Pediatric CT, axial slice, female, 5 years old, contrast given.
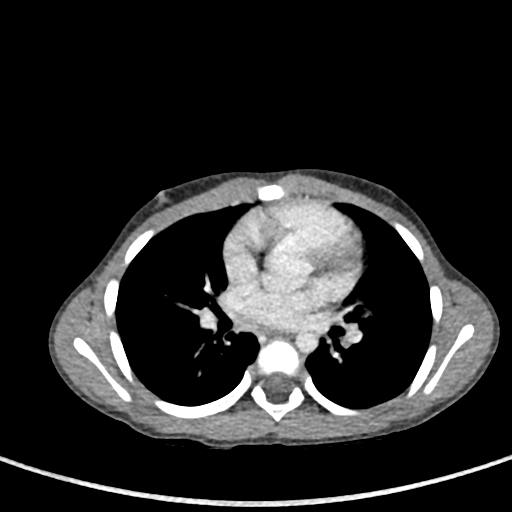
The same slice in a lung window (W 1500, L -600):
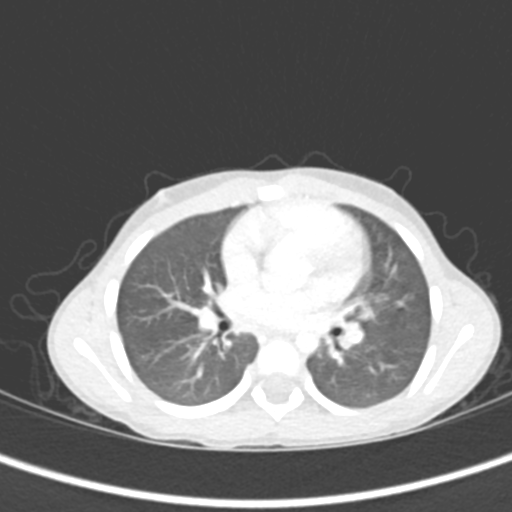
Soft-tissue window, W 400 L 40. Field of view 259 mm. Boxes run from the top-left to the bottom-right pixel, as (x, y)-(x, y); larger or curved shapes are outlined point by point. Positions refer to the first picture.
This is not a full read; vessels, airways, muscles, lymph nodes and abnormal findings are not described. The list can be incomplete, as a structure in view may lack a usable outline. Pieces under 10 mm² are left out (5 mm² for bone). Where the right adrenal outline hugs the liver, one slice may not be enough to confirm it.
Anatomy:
Right lung: outline (236, 206) (244, 206) (245, 209) (231, 222) (221, 242) (221, 261) (227, 283) (213, 289) (205, 271) (201, 288) (208, 297) (207, 303) (201, 307) (180, 301) (172, 304) (196, 316) (199, 328) (207, 333) (194, 351) (194, 359) (209, 340) (217, 344) (219, 339) (225, 348) (229, 347) (232, 342) (226, 337) (230, 333) (254, 336) (257, 352) (243, 370) (239, 382) (224, 395) (198, 405) (174, 403) (149, 389) (128, 360) (116, 319) (120, 284) (132, 261) (161, 232) (185, 218). Right nipple area at (153, 191)-(173, 209). The heart is at outline (289, 198) (324, 202) (346, 216) (361, 234) (359, 277) (335, 308) (323, 333) (242, 323) (235, 321) (223, 306) (223, 296) (229, 284) (223, 245) (229, 232) (254, 206). Vertebral canal at (263, 372)-(292, 400). The esophagus is at (265, 329)-(295, 339). Left lung at outline (344, 205) (369, 212) (399, 235) (419, 263) (429, 291) (429, 339) (413, 378) (396, 395) (367, 407) (349, 407) (329, 399) (316, 386) (306, 366) (308, 357) (323, 343) (327, 353) (341, 365) (344, 362) (342, 350) (358, 344) (364, 337) (360, 324) (347, 317) (356, 309) (360, 310) (358, 317) (362, 320) (374, 315) (362, 296) (349, 298) (370, 267) (370, 251) (362, 227) (342, 208); (330, 327)-(342, 339). Bone: outline (78, 338) (85, 342) (107, 373) (126, 391) (129, 396) (128, 399) (123, 399) (99, 368) (76, 349) (74, 342); (104, 281)-(117, 313); outline (113, 333) (118, 337) (122, 345) (129, 367) (129, 377) (127, 377) (122, 372) (112, 351) (110, 336); (126, 232)-(151, 260); outline (246, 374) (249, 375) (250, 382) (245, 391) (231, 405) (215, 413) (201, 417) (179, 417) (164, 411) (158, 406) (159, 402) (165, 402) (178, 406) (201, 406) (208, 404) (230, 393) (241, 382); outline (256, 387) (259, 387) (263, 392) (266, 400) (274, 405) (285, 404) (289, 400) (290, 395) (295, 389) (298, 389) (301, 392) (302, 399) (295, 407) (287, 411) (280, 418) (275, 419) (256, 402) (252, 394) (253, 390); (259, 186)-(283, 199); (259, 341)-(297, 373); outline (308, 379) (311, 381) (315, 389) (322, 396) (334, 404) (350, 411) (351, 413) (340, 415) (332, 412) (322, 405) (307, 390) (306, 381); (397, 226)-(422, 257); outline (432, 347) (435, 349) (435, 356) (429, 372) (423, 383) (413, 393) (411, 393) (410, 390) (414, 379) (427, 352); outline (467, 325) (470, 325) (473, 328) (471, 336) (453, 352) (434, 387) (429, 392) (427, 392) (425, 390) (426, 385) (434, 376) (451, 350) (460, 331); (430, 287)-(441, 318). Body surface (skin) at outline (291, 169) (323, 169) (369, 180) (396, 194) (418, 215) (445, 257) (480, 289) (497, 317) (497, 345) (476, 383) (447, 408) (408, 431) (371, 441) (306, 448) (274, 445) (213, 448) (190, 441) (150, 437) (80, 398) (66, 384) (52, 361) (50, 329) (63, 302) (101, 260) (129, 219) (160, 192) (190, 180) (225, 172).